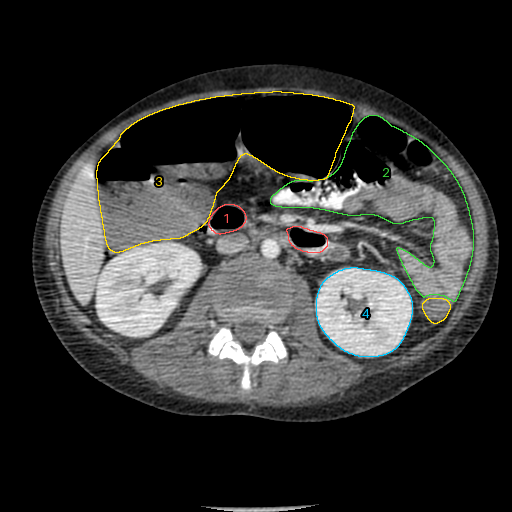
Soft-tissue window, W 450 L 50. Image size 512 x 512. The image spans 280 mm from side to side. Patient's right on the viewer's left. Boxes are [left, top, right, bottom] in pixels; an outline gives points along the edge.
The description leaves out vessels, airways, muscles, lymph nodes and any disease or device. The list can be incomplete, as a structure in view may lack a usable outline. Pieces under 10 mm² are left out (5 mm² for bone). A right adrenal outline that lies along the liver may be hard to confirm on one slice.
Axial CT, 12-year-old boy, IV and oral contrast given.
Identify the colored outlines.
1: duodenum
2: small intestine
3: large intestine
4: left kidney
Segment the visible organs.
| Structure | Location |
|---|---|
| Liver | outline 95,156 97,157 93,170 93,185 103,253 91,297 88,302 81,305 74,297 62,267 61,221 66,197 76,177 85,164 |
| Duodenum | [208, 204, 246, 234]; [286, 226, 327, 252] |
| Small intestine | outline 368,115 378,115 421,141 447,166 461,187 472,223 473,250 469,269 455,301 438,294 423,297 412,284 396,250 399,247 430,267 434,261 430,251 434,229 431,217 392,223 373,214 347,215 312,207 281,207 270,203 271,196 291,181 318,180 332,174 342,161 352,132 |
| Large intestine | outline 272,91 324,96 354,106 326,178 307,180 290,177 245,153 216,193 209,217 201,227 180,238 153,240 119,252 108,248 98,200 96,170 100,159 126,128 149,114 178,104 215,96; [422, 298, 450, 323] |
| Right kidney | outline 168,241 182,242 198,253 201,269 193,283 181,293 164,324 151,335 129,337 107,328 98,316 95,303 96,288 106,264 122,252 |
| Left kidney | outline 350,267 394,276 411,297 412,314 405,335 399,345 386,354 358,356 348,353 329,339 318,323 316,297 320,285 333,273 |
| Skeleton | outline 223,328 229,330 232,336 232,340 240,346 243,353 248,358 247,362 243,361 237,363 231,358 226,357 221,359 218,354 214,355 210,353 210,343 215,335; [242, 370, 249, 389]; [252, 332, 286, 364] |
| Outer skin contour | outline 258,64 291,64 333,70 368,82 406,102 431,121 459,150 479,178 494,213 498,238 497,275 487,313 476,333 450,362 437,371 384,403 347,417 290,422 244,415 197,416 173,413 142,403 108,387 76,362 52,329 36,292 32,268 36,219 48,187 66,160 96,131 146,96 191,76 |